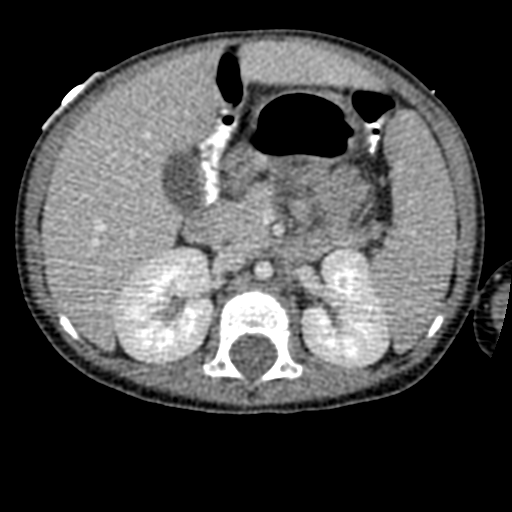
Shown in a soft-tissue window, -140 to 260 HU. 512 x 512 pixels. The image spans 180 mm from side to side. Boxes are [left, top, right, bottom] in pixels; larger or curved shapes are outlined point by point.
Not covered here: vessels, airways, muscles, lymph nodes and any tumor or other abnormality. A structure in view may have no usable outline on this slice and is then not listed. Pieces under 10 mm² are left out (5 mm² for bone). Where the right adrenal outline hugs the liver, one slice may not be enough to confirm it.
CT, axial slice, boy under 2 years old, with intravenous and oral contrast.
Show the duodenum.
At [182, 209, 215, 246]; [223, 176, 241, 195].
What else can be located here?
Liver: outline 220,45 223,47 212,73 217,110 211,127 191,148 170,145 157,167 159,193 181,216 177,237 173,246 141,263 123,286 112,312 114,349 105,352 75,330 57,308 46,282 42,226 54,162 78,122 112,89 152,66; outline 264,41 298,42 333,52 363,67 391,88 281,84 257,80 248,83 239,46
Right kidney: outline 177,247 195,248 207,257 209,281 206,294 213,306 211,324 203,343 193,353 166,364 145,363 130,357 122,349 114,331 114,308 143,264
Gallbladder: outline 173,147 192,152 200,173 201,191 199,209 189,215 182,215 169,204 160,189 160,165 167,152
Large intestine: outline 232,44 237,45 248,100 237,132 221,157 222,196 203,208 201,206 202,174 193,146 216,121 219,99 213,74 221,54; outline 352,87 389,92 395,94 400,99 399,108 388,118 385,124 377,153 373,158 370,158 368,155 364,133 346,100 348,90
Pancreas: outline 264,186 274,198 274,207 261,218 267,233 265,245 248,254 221,247 210,231 207,221 208,210 220,200 240,196
Stomach: outline 290,87 326,91 348,108 357,130 349,159 341,163 291,159 274,163 257,175 244,179 228,174 223,168 224,154 241,138 253,106 262,97
Spinal canal: outline 250,333 258,333 266,336 272,341 277,350 277,357 275,361 265,372 255,379 250,379 244,375 234,365 229,357 229,350 234,340 243,334
Small intestine: outline 290,161 351,167 362,172 371,193 371,207 379,212 384,222 378,239 367,246 335,247 310,261 289,257 283,243 296,238 300,230 295,226 291,212 279,201 269,171 277,164
Left kidney: outline 338,248 356,249 368,258 369,282 387,323 388,348 377,361 366,366 343,367 325,361 312,353 302,338 301,316 306,307 324,307 332,323 336,327 338,324 345,299 331,289 320,270 321,260
Spleen: outline 405,108 411,108 422,116 443,152 456,203 457,231 453,264 443,301 417,344 404,353 396,354 387,313 374,290 370,271 371,261 385,244 393,221 384,135 389,120
Bones: [60, 316, 77, 337]; outline 252,291 271,296 285,311 288,321 286,328 289,332 288,353 291,360 302,368 298,376 262,379 278,358 278,350 268,336 258,332 243,333 230,345 229,359 240,377 212,376 204,371 204,365 216,357 219,348 221,315 225,305 237,295
Skin surface: outline 260,28 324,32 376,50 416,76 452,114 471,150 482,191 486,247 478,286 481,288 500,265 510,266 507,300 510,309 498,328 490,356 479,347 470,313 452,345 436,364 414,384 397,393 325,410 219,414 152,403 112,389 75,368 43,334 22,292 14,242 20,181 40,130 71,102 85,83 113,62 188,36